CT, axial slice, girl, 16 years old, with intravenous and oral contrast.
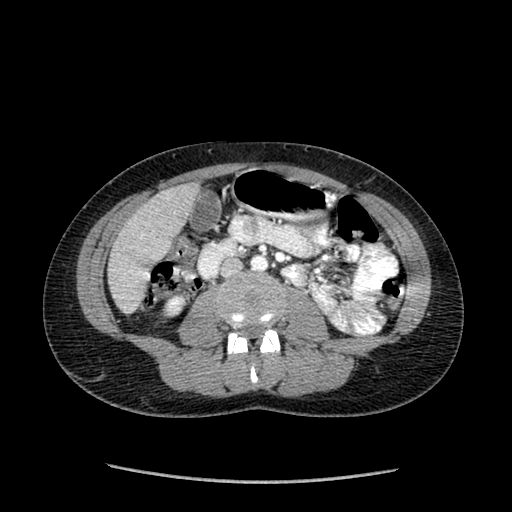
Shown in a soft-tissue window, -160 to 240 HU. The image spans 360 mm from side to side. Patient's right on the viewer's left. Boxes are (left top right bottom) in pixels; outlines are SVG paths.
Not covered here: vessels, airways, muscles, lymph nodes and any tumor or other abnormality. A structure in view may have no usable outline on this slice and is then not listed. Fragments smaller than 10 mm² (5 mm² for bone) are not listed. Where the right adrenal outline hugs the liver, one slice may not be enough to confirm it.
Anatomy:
The liver is at outline M187 182H199L200 185L185 220L166 252L149 270L139 304L131 313L125 314L114 301L108 284V262L114 242L128 219L149 199L162 190Z. The large bowel is at outline M185 233L195 236L200 244L194 266L203 281L201 289L190 303L186 302L183 295L175 293L155 310L141 311L140 305L152 269L166 256L176 240Z; (331 193 381 244); (381 272 406 313). Right kidney at (164 295 183 317). Gallbladder: (190 189 221 231). Duodenum at outline M225 239L234 242L238 253L236 255H229L221 263L217 273V277L210 280H205L197 266L199 253L204 245Z. Small bowel: outline M240 214L257 216L277 224L297 225L326 218L327 233L337 242L357 247L383 244L397 260L398 267L394 275L382 282L376 299L377 307L387 316L381 330L368 336L351 335L340 330L327 319L306 288L288 282L280 272L288 264L302 265L316 282L329 286L339 298H344L357 265L348 261L339 249L332 247L301 258L266 242L243 244L228 231L231 220Z. The stomach is at outline M252 168L276 170L317 184L328 193L331 199L329 210L316 219L299 221L266 216L240 206L232 196V183L239 173Z. Bone: (228 334 247 353); (233 314 242 321); (250 368 257 381); (260 330 279 352); (262 314 270 320). The body surface (skin) is at outline M223 140L295 142L346 154L389 176L423 208L449 249L463 299V326L457 352L445 374L428 391L399 407L351 417H312L265 409L207 417H156L105 403L83 390L64 372L46 337L42 300L50 262L73 218L101 187L133 164L173 148Z.